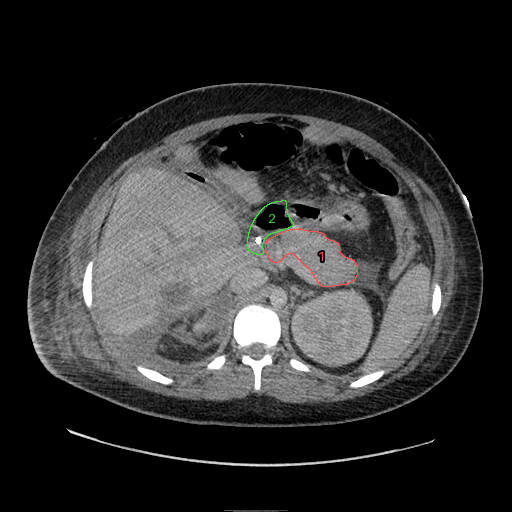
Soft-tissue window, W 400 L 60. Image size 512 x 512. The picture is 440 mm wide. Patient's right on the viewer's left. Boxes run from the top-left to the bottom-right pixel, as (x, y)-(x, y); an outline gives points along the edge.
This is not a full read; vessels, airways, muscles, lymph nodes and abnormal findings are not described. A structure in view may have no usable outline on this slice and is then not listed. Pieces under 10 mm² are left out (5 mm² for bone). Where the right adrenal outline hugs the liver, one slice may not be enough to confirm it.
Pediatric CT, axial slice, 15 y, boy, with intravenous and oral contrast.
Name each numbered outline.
1: pancreas
2: duodenum
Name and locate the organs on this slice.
- Liver: outline (190, 143) (195, 145) (207, 167) (223, 166) (247, 174) (261, 186) (264, 198) (243, 213) (241, 233) (246, 249) (265, 258) (268, 265) (265, 268) (247, 265) (239, 269) (213, 293) (175, 316) (151, 338) (135, 344) (117, 343) (103, 331) (94, 303) (94, 266) (102, 228) (116, 193) (132, 170) (147, 162) (163, 162); outline (307, 126) (315, 126) (321, 128) (343, 139) (341, 141) (330, 140) (322, 144) (312, 143) (303, 134) (303, 130)
- Right kidney: outline (183, 322) (185, 323) (187, 330) (194, 337) (197, 345) (191, 345) (180, 341) (170, 333) (170, 328) (172, 326)
- Right adrenal gland: outline (226, 289) (229, 290) (231, 293) (232, 309) (225, 328) (221, 333) (210, 331) (204, 334) (196, 335) (194, 333) (195, 323) (201, 317) (206, 306) (214, 296) (222, 290)
- Large intestine: outline (251, 121) (279, 122) (296, 128) (303, 141) (301, 150) (290, 161) (259, 172) (247, 173) (223, 164) (212, 148) (212, 135) (225, 126); outline (332, 142) (348, 144) (364, 151) (399, 179) (402, 188) (401, 197) (415, 228) (418, 245) (412, 260) (394, 281) (387, 277) (388, 268) (396, 259) (397, 249) (386, 207) (374, 191) (360, 184) (341, 167) (333, 166) (326, 160) (324, 151)
- Duodenum: outline (281, 200) (286, 201) (287, 213) (293, 222) (293, 225) (269, 234) (263, 241) (262, 247) (264, 252) (262, 254) (256, 254) (249, 251) (246, 246) (247, 237) (254, 218) (267, 204)
- Spinal canal: outline (253, 342) (261, 343) (264, 346) (264, 354) (262, 357) (254, 358) (249, 354) (248, 346)
- Pancreas: outline (298, 228) (321, 232) (330, 240) (337, 242) (340, 252) (354, 260) (357, 265) (355, 279) (346, 284) (322, 286) (311, 271) (292, 253) (287, 254) (278, 262) (271, 261) (265, 250) (266, 241) (285, 230)
- Stomach: outline (302, 198) (341, 198) (357, 202) (367, 210) (370, 217) (369, 226) (357, 231) (326, 231) (306, 228) (293, 219) (287, 204) (288, 200)
- Left kidney: outline (342, 290) (356, 292) (364, 298) (371, 312) (373, 327) (369, 341) (358, 359) (338, 366) (329, 366) (311, 359) (299, 348) (292, 334) (290, 321) (294, 311) (305, 302)
- Spleen: outline (419, 262) (426, 265) (431, 274) (426, 312) (421, 327) (408, 346) (396, 358) (374, 369) (366, 369) (364, 361) (380, 329) (392, 294) (404, 274)
- Bones: outline (90, 262) (92, 298) (91, 304) (89, 306) (84, 299) (82, 289) (86, 268); outline (138, 367) (156, 371) (163, 376) (169, 378) (171, 381) (169, 383) (162, 383) (152, 380) (145, 376) (138, 369); outline (220, 356) (223, 356) (224, 358) (223, 364) (217, 369) (209, 368) (208, 365) (217, 357); outline (251, 305) (258, 305) (263, 308) (270, 309) (278, 317) (280, 333) (274, 345) (267, 347) (264, 343) (256, 341) (248, 345) (241, 346) (236, 341) (234, 337) (234, 321) (236, 316) (242, 309); outline (266, 354) (268, 354) (271, 357) (272, 361) (270, 364) (266, 364) (262, 367) (260, 374) (260, 385) (259, 388) (256, 389) (254, 386) (254, 371) (250, 365) (245, 364) (242, 361) (242, 358) (245, 355) (257, 361) (260, 360); outline (292, 359) (295, 359) (307, 366) (308, 370) (304, 371) (294, 368) (290, 363); outline (377, 371) (383, 372) (377, 379) (362, 386) (355, 387) (351, 385) (353, 382) (361, 377); outline (437, 285) (439, 287) (441, 298) (439, 308) (436, 313) (434, 313) (432, 310) (432, 298) (434, 289)
- Skin surface: outline (233, 82) (309, 86) (381, 104) (410, 123) (430, 142) (463, 192) (471, 211) (483, 265) (479, 315) (471, 340) (455, 367) (420, 397) (373, 417) (331, 425) (200, 425) (127, 409) (59, 379) (40, 361) (28, 327) (28, 282) (42, 233) (72, 180) (115, 126) (127, 116) (177, 92)